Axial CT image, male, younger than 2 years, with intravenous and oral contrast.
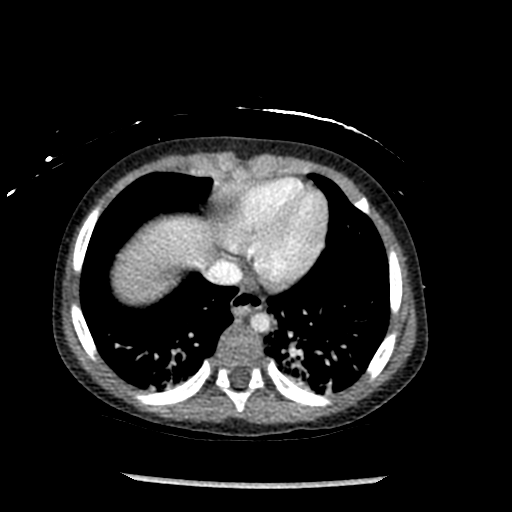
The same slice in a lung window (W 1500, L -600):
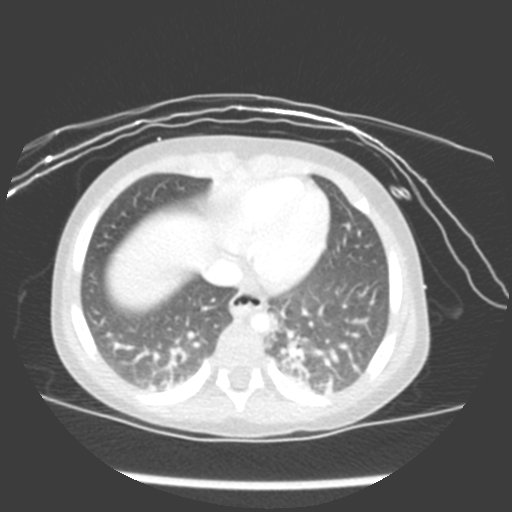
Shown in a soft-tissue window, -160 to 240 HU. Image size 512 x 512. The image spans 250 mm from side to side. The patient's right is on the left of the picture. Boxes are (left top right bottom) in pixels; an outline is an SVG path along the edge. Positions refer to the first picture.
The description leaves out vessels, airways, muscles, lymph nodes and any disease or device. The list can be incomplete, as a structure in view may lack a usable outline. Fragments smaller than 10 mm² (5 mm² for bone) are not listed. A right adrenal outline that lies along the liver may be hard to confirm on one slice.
Anatomy:
[{"structure": "vertebral canal", "location": ["outline M236 364L245 365L251 371L249 383L245 387H234L229 382L228 370L231 366Z"]},
{"structure": "right lung", "location": ["outline M162 172L205 178L211 182L206 194L190 206L167 209L149 216L125 239L112 255L107 268L106 283L111 298L122 308L145 311L165 300L194 274L211 284L230 286L236 291L228 304L231 321L219 334L212 353L204 357L194 371L178 377L174 375L178 359L184 362L187 358V353L176 346L169 349V360L165 366L167 374L159 382L132 383L108 364L94 341L80 298L82 270L94 228L112 201L138 179Z"], "area": "area 37.4 cm²"},
{"structure": "left lung", "location": ["outline M314 173L336 183L350 201L371 219L383 242L388 264L389 323L385 335L365 371L351 385L339 391L317 392L300 377L280 369L265 353L263 343L276 322L267 310L268 297L300 279L325 245L328 206L324 195L309 177Z"], "area": "area 39.0 cm²"},
{"structure": "heart", "location": ["outline M280 175L298 176L313 184L325 198L328 217L323 244L313 262L292 284L269 293L243 257L229 253L219 245L212 228V209L215 196L222 188L242 179Z"], "area": "area 23.9 cm²"},
{"structure": "esophagus", "location": ["outline M246 290L259 294L264 300V305L262 309L252 313L247 317L235 316L231 311L230 302L239 292Z"], "area": "area 1.7 cm²"},
{"structure": "liver", "location": ["outline M165 215L205 218L217 254L201 269L183 270L174 286L153 301L142 305L125 303L116 296L112 287L114 262L141 228Z"], "area": "area 15.4 cm²"},
{"structure": "bone", "location": ["outline M74 306L78 308L80 311L91 336L94 346L92 358L82 345L75 329L72 319V308Z", "outline M95 210L97 211L95 222L89 236L80 267L77 270L74 268L73 263L76 242L82 227L89 216Z", "outline M206 361L209 365V373L207 377L200 387L193 394L185 399L169 404H149L144 403L138 398V396H146L155 393H161L182 385L193 377Z", "outline M220 370L226 371V376L229 383L226 388L228 390L237 394L249 392L248 396L243 403V408L240 411L238 410L234 401L217 383L218 374Z", "(249 369 263 389)", "outline M271 362H273L275 367L281 374L299 388L317 396H320L327 400L328 402L323 405L302 404L284 395L278 389L269 374L268 366Z", "(355 198 367 211)", "outline M392 334L394 335V342L388 360L380 372L374 377H372V374L368 370L370 363L381 344L385 339Z", "outline M392 252L395 254L400 269L402 288L400 303L395 311L392 308L390 300V254Z"]},
{"structure": "body surface (skin)", "location": ["outline M200 136L279 139L319 146L358 165L393 200L417 254L428 338L425 356L417 372L399 392L373 412L329 429L229 438L167 427L119 411L87 390L64 363L53 332V287L62 237L76 207L96 180L127 155L157 142Z"]}]